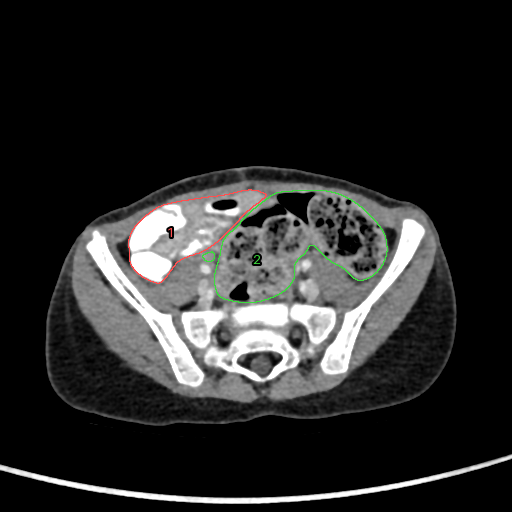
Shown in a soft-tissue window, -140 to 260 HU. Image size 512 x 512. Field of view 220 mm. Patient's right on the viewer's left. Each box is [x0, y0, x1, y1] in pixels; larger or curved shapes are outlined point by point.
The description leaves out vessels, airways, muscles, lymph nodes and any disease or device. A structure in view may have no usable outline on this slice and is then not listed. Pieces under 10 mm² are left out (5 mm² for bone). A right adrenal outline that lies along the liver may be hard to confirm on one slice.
Pediatric CT, axial slice, boy aged 3, contrast given.
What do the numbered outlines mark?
1: small intestine
2: large intestine
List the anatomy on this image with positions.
- Small intestine: outline 248,189 266,195 213,245 178,261 161,282 150,281 133,269 129,261 128,239 134,226 150,211 171,202; 12.3 cm²
- Large intestine: [202, 251, 214, 261]; outline 292,190 331,191 361,206 385,235 387,251 381,267 372,276 357,280 310,245 294,265 292,282 281,293 256,302 220,297 215,289 214,273 225,236 270,195; 23.9 cm²
- Bones: outline 94,231 105,238 107,247 118,267 144,299 160,313 171,316 176,333 203,374 198,385 192,386 178,381 164,349 145,318 112,285 98,266 86,247 92,240; outline 207,309 211,311 221,311 224,315 209,331 208,343 204,347 198,347 187,337 185,333 184,325 182,322 182,314 184,312 204,311; outline 250,330 270,330 282,336 292,348 299,349 302,346 310,346 310,353 304,359 299,360 293,367 288,367 269,379 266,378 283,358 279,352 271,349 263,349 251,350 239,355 235,362 242,368 255,373 262,380 252,379 236,371 228,371 214,362 206,361 205,355 209,348 213,347 218,350 225,350 240,334; outline 265,304 283,304 287,307 289,312 295,304 329,308 335,313 335,321 326,337 319,343 313,343 304,324 301,321 293,319 289,314 287,315 287,321 283,325 275,326 261,321 241,325 233,316 235,311 239,308; outline 405,219 414,220 424,229 413,255 396,278 370,306 359,327 346,370 331,374 324,372 321,362 327,348 335,340 341,329 345,314 363,302 384,276 397,250
- Skin surface: outline 243,166 282,167 340,178 411,203 427,215 441,242 456,302 454,340 438,377 424,392 404,403 324,419 265,417 227,425 151,426 117,421 70,406 57,394 48,376 45,327 56,280 74,241 98,217 165,185 205,172